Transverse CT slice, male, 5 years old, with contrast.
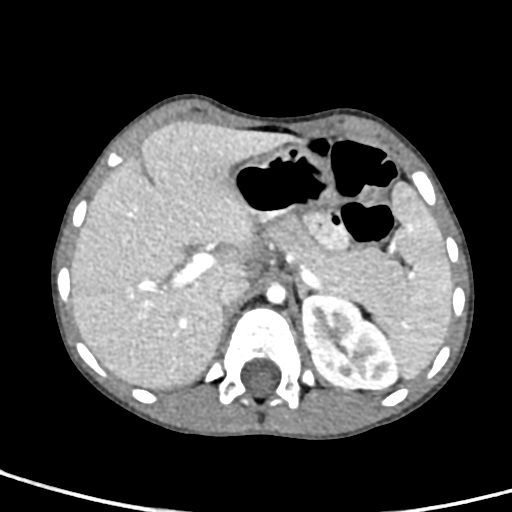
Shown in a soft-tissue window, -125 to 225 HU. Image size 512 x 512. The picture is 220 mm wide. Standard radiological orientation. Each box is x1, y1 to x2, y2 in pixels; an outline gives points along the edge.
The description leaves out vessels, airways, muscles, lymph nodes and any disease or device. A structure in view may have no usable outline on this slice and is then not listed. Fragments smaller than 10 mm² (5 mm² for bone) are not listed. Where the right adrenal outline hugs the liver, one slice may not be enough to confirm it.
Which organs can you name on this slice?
Spinal canal, liver, spleen, stomach, pancreas, small intestine, large intestine, left adrenal gland and left kidney.
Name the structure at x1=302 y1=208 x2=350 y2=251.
Small intestine.
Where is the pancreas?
Outline [292, 213, 298, 217, 308, 237, 324, 250, 350, 253, 374, 247, 400, 264, 407, 281, 408, 315, 403, 328, 391, 335, 359, 302, 326, 293, 306, 265, 294, 255, 284, 253, 270, 238, 261, 234, 266, 226].
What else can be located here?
- Spinal canal: x1=242 y1=359 x2=279 y2=395
- Liver: outline [181, 121, 241, 131, 286, 134, 298, 141, 287, 141, 262, 155, 246, 157, 231, 168, 229, 186, 254, 226, 249, 273, 229, 279, 219, 288, 223, 309, 221, 334, 203, 373, 184, 385, 145, 388, 109, 371, 84, 341, 72, 302, 73, 260, 88, 209, 103, 183, 151, 133]
- Spleen: outline [398, 182, 415, 191, 435, 220, 445, 247, 451, 283, 447, 331, 429, 364, 408, 379, 402, 375, 390, 342, 408, 323, 409, 285, 415, 274, 397, 248, 402, 224, 394, 212, 393, 189]
- Stomach: outline [288, 146, 301, 147, 320, 163, 329, 182, 329, 196, 322, 203, 295, 209, 268, 223, 260, 224, 251, 216, 234, 190, 232, 172, 240, 164, 256, 162]
- Large intestine: outline [317, 136, 355, 138, 379, 146, 397, 162, 399, 174, 389, 191, 389, 198, 399, 223, 386, 244, 359, 246, 347, 233, 328, 171, 306, 147, 306, 142]
- Left adrenal gland: x1=295 y1=277 x2=306 y2=298
- Left kidney: outline [315, 295, 350, 302, 365, 321, 380, 330, 397, 367, 397, 378, 393, 383, 379, 389, 347, 389, 321, 375, 305, 341, 302, 320, 304, 301]
- Skeleton: x1=58 y1=268 x2=69 y2=299; x1=73 y1=201 x2=86 y2=226; outline [79, 343, 83, 344, 87, 348, 105, 375, 98, 373, 83, 359, 77, 349, 77, 345]; x1=108 y1=153 x2=121 y2=165; x1=133 y1=389 x2=155 y2=403; x1=206 y1=363 x2=222 y2=381; outline [256, 309, 268, 309, 280, 315, 287, 323, 293, 338, 300, 366, 296, 380, 297, 405, 294, 408, 277, 393, 282, 372, 265, 352, 262, 356, 254, 356, 245, 361, 241, 367, 239, 376, 244, 391, 228, 403, 220, 400, 220, 385, 227, 375, 224, 359, 232, 334, 239, 320, 247, 312]; x1=242 y1=398 x2=248 y2=404; x1=271 y1=400 x2=279 y2=405; x1=303 y1=370 x2=313 y2=384; x1=382 y1=389 x2=407 y2=405; x1=412 y1=172 x2=435 y2=204; x1=428 y1=347 x2=449 y2=377; x1=446 y1=238 x2=457 y2=261; x1=453 y1=288 x2=464 y2=315
- Outer skin contour: outline [181, 94, 205, 96, 245, 112, 266, 116, 295, 116, 331, 109, 360, 110, 387, 122, 423, 156, 439, 180, 461, 226, 474, 287, 471, 329, 462, 357, 448, 380, 427, 401, 392, 422, 339, 439, 313, 440, 271, 435, 208, 437, 173, 431, 135, 415, 105, 396, 78, 370, 62, 341, 51, 292, 51, 261, 64, 212, 78, 185, 110, 140, 152, 105]